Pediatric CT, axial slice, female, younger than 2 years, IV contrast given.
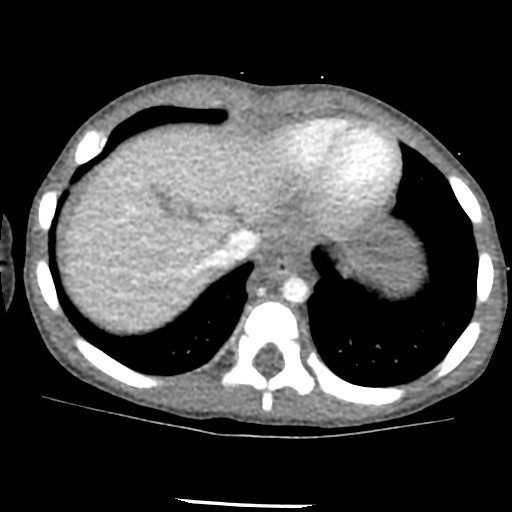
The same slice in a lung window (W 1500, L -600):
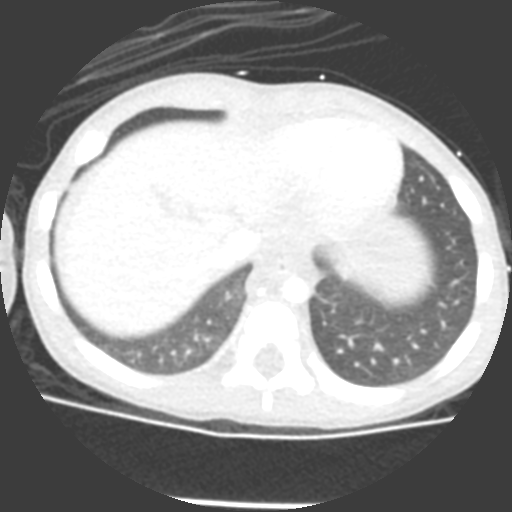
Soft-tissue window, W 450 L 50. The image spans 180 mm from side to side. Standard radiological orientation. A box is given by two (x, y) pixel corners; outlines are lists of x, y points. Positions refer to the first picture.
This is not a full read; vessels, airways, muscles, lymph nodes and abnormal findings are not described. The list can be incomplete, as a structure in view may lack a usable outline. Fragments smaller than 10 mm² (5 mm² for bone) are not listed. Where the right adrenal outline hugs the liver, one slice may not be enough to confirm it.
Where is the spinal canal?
At (259, 351)-(280, 371).
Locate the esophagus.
At (268, 255)-(294, 282).
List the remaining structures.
Right lung: outline (56, 219) (55, 260) (67, 295) (84, 316) (114, 334) (139, 334) (161, 327) (185, 310) (215, 280) (250, 262) (252, 269) (246, 282) (247, 300) (230, 336) (206, 363) (175, 375) (137, 371) (96, 347) (72, 325) (60, 303) (51, 271) (49, 245); (57, 192)-(68, 214); outline (153, 106) (217, 109) (225, 111) (227, 117) (219, 124) (171, 123) (138, 133) (123, 141) (77, 181) (72, 182) (72, 178) (77, 170) (94, 159) (103, 150) (110, 133) (119, 123) (136, 112)
Left lung: outline (402, 146) (414, 150) (442, 175) (471, 223) (477, 251) (475, 300) (467, 324) (430, 369) (402, 383) (359, 385) (335, 373) (314, 342) (308, 301) (324, 274) (313, 258) (316, 254) (327, 259) (340, 279) (360, 286) (374, 298) (388, 304) (407, 304) (432, 283) (432, 263) (426, 242) (405, 217) (395, 213) (404, 175)
Heart: outline (308, 111) (341, 111) (373, 120) (392, 135) (399, 149) (401, 172) (388, 207) (369, 227) (346, 241) (338, 242) (323, 236) (283, 201) (262, 170) (250, 144) (253, 130) (267, 120)
Liver: outline (230, 126) (240, 126) (248, 132) (251, 155) (274, 193) (319, 236) (303, 242) (281, 228) (265, 238) (247, 229) (235, 228) (201, 266) (205, 272) (214, 271) (216, 278) (162, 325) (126, 334) (111, 331) (88, 318) (68, 292) (62, 240) (72, 210) (89, 181) (120, 149) (143, 136) (172, 129)
Bones: (36, 261)-(57, 309); (38, 192)-(56, 229); (75, 131)-(105, 163); outline (77, 340) (81, 340) (88, 343) (133, 372) (154, 380) (157, 383) (149, 387) (137, 387) (128, 385) (112, 377) (95, 366) (85, 357) (76, 344); outline (268, 302) (285, 306) (295, 318) (297, 337) (293, 340) (299, 346) (301, 364) (314, 383) (308, 393) (301, 394) (291, 386) (270, 390) (267, 387) (258, 389) (250, 384) (233, 385) (222, 382) (225, 375) (238, 362) (239, 341) (246, 334) (244, 325) (247, 318) (258, 306) with a hole (269, 341) (282, 352) (285, 365) (267, 382) (252, 366) (251, 361) (256, 352); (262, 392)-(272, 410); outline (312, 353) (315, 354) (318, 361) (330, 372) (345, 382) (361, 387) (396, 389) (401, 390) (402, 392) (397, 399) (380, 405) (360, 404) (346, 401) (326, 393) (321, 388) (316, 373) (307, 361); outline (473, 322) (476, 322) (479, 325) (479, 333) (474, 344) (455, 367) (442, 375) (438, 375) (441, 369) (440, 366) (445, 360) (448, 353) (464, 331); (450, 177)-(481, 222); (477, 253)-(493, 301)
Skin surface: outline (191, 74) (217, 75) (263, 84) (322, 83) (357, 90) (392, 106) (421, 126) (466, 172) (485, 199) (511, 269) (507, 272) (510, 308) (485, 364) (470, 383) (425, 409) (389, 421) (343, 428) (264, 427) (187, 419) (136, 405) (83, 381) (54, 356) (26, 306) (16, 297) (1, 293) (1, 231) (14, 231) (23, 224) (60, 154) (91, 117) (143, 86)